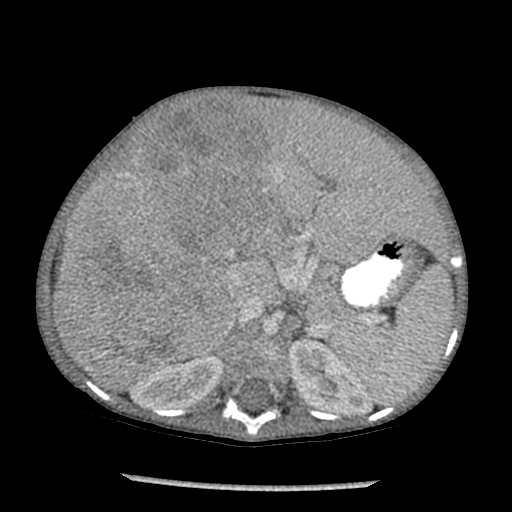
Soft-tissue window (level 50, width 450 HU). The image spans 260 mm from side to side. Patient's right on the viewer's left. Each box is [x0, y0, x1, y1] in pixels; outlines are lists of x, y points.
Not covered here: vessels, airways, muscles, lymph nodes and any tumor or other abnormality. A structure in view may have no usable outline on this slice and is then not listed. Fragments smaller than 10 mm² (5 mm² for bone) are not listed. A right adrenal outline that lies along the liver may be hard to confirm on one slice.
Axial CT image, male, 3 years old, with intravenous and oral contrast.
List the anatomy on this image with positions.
The liver is at outline 210,94 241,94 314,104 383,138 410,163 431,195 446,231 452,268 418,239 403,233 391,233 358,259 323,261 289,296 241,316 213,351 162,363 138,375 124,388 106,385 72,358 54,321 52,296 66,224 92,180 135,130 178,101; 182.5 cm². The right kidney is at outline 205,356 218,357 222,362 223,371 216,386 193,405 177,409 152,408 136,403 130,397 130,385 142,375 164,366 181,364; 9.1 cm². The spinal canal is at [239, 378, 270, 409]. Left kidney at outline 301,338 311,338 321,342 351,370 369,395 373,405 371,410 360,415 347,416 316,408 306,402 296,385 289,360 290,345; 10.8 cm². The pancreas is at [306, 285, 340, 323]; 2.7 cm². Spleen at outline 431,263 444,266 451,279 454,309 445,346 430,373 418,386 396,403 380,405 356,372 329,344 327,337 332,330 345,325 392,327 398,305; 23.7 cm². Stomach: outline 391,236 410,239 421,247 424,255 421,270 411,286 393,304 378,311 361,311 343,298 340,292 340,278 348,266 364,259 383,240; 11.2 cm². Bones at outline 88,382 107,395 108,399 104,399 98,395 88,385; [156, 409, 182, 415]; outline 230,400 236,405 237,409 240,412 245,414 252,420 268,411 273,412 275,414 275,417 262,423 255,433 249,433 247,426 244,422 231,416 226,417 223,414 222,411 227,406; [312, 411, 336, 419]; [369, 408, 392, 420]; [446, 330, 457, 355]; [452, 258, 460, 265]. The skin surface is at outline 210,86 287,89 348,106 407,143 437,178 453,212 465,253 466,320 461,340 447,369 432,390 403,415 380,425 344,433 261,442 236,441 167,429 114,413 74,386 52,361 42,341 36,317 36,278 46,236 64,198 97,153 138,114 173,94.